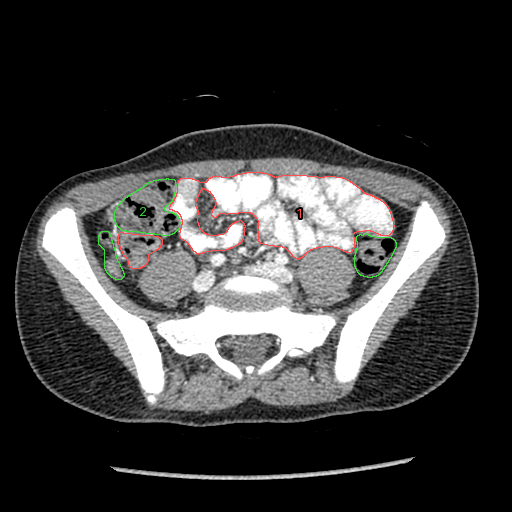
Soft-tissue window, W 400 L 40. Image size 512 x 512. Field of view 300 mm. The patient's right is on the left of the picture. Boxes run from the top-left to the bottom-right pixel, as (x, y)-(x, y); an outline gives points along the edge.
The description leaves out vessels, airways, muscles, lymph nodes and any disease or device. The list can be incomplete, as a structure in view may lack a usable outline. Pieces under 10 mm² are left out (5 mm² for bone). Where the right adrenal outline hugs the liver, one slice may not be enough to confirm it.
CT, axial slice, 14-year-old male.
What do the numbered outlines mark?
1: small bowel
2: large bowel
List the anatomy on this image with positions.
- Small bowel: (118, 231)-(162, 268); outline (246, 172) (262, 172) (275, 177) (345, 178) (387, 205) (393, 230) (389, 235) (357, 231) (353, 234) (351, 252) (323, 246) (311, 249) (297, 259) (284, 247) (260, 243) (258, 221) (251, 213) (220, 213) (213, 217) (211, 212) (215, 200) (203, 188) (195, 205) (199, 227) (205, 233) (222, 234) (239, 220) (245, 227) (243, 239) (237, 245) (225, 250) (196, 253) (179, 236) (180, 215) (169, 209) (177, 192) (178, 180) (192, 178) (205, 182) (212, 176) (228, 177)
- Large bowel: outline (101, 231) (108, 231) (111, 236) (117, 260) (124, 273) (124, 276) (121, 279) (115, 279) (111, 277) (104, 268) (104, 250) (98, 244) (98, 235); outline (166, 178) (174, 179) (176, 185) (173, 199) (164, 209) (178, 216) (179, 228) (169, 235) (121, 230) (114, 221) (114, 211) (117, 205) (125, 197) (148, 182); (354, 233)-(396, 277)
- Bone: outline (64, 208) (74, 212) (83, 252) (98, 283) (116, 304) (143, 320) (153, 337) (160, 353) (163, 385) (159, 392) (151, 394) (155, 398) (152, 402) (147, 398) (151, 394) (142, 387) (132, 355) (119, 328) (80, 280) (42, 245) (45, 225); outline (209, 305) (226, 309) (227, 312) (248, 313) (266, 312) (285, 306) (297, 314) (331, 316) (335, 323) (320, 345) (309, 351) (298, 347) (296, 349) (302, 352) (296, 355) (286, 352) (279, 362) (261, 373) (258, 372) (261, 367) (280, 351) (279, 336) (271, 332) (227, 333) (219, 336) (214, 342) (217, 352) (239, 369) (241, 377) (237, 378) (204, 352) (191, 355) (177, 352) (158, 332) (159, 323) (196, 316); outline (240, 276) (243, 276) (255, 282) (273, 282) (278, 287) (274, 291) (261, 290) (260, 292) (256, 291) (249, 293) (243, 292) (241, 290) (236, 292) (235, 290) (228, 287) (223, 288) (226, 284); (246, 366)-(253, 373); outline (424, 201) (443, 228) (445, 237) (408, 276) (381, 313) (368, 336) (355, 376) (348, 381) (340, 381) (336, 376) (335, 366) (342, 329) (348, 317) (365, 305) (396, 269) (409, 241) (417, 211)
- Body surface (skin): outline (259, 123) (288, 124) (319, 132) (373, 156) (414, 168) (432, 178) (450, 195) (467, 226) (479, 289) (475, 332) (461, 364) (434, 390) (401, 407) (295, 423) (236, 423) (209, 427) (126, 423) (98, 417) (60, 399) (31, 368) (16, 323) (14, 283) (18, 252) (28, 221) (38, 204) (54, 187) (76, 174) (121, 162) (182, 134)